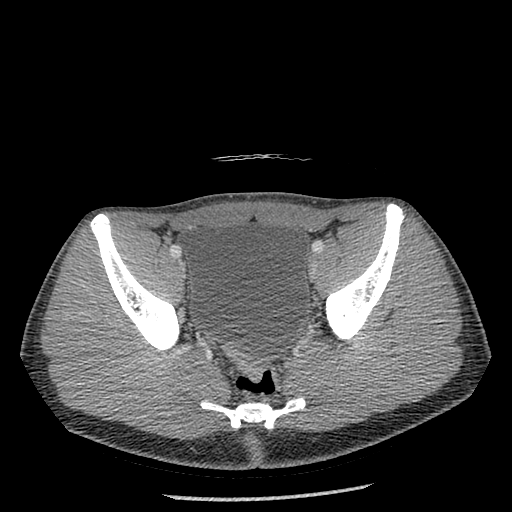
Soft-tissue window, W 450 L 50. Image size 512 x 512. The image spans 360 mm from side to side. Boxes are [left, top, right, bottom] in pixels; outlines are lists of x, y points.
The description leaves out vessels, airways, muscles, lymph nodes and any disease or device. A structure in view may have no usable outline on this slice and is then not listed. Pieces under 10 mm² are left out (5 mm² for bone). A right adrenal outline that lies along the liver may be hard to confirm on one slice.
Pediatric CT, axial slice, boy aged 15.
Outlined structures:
- Large intestine: [222, 348, 243, 363]
- Urinary bladder: outline 247,224 290,227 309,237 306,276 310,305 307,326 286,352 269,360 248,357 210,338 196,325 191,311 186,257 177,239 182,231 189,228
- Rectum: outline 250,362 271,364 276,368 279,374 280,390 275,398 251,398 237,393 233,380 234,370 237,366
- Bones: outline 99,214 107,217 117,252 136,281 173,307 177,317 178,332 175,341 168,348 160,350 150,344 121,307 108,279 98,242 90,225; outline 298,398 303,399 305,403 304,406 300,409 295,409 278,416 274,420 271,427 266,427 263,420 256,422 246,421 243,419 238,427 233,427 230,419 223,412 214,409 205,409 201,405 203,402 209,402 230,410 234,410 241,404 266,404 274,410 279,410 291,400; outline 390,204 400,208 403,218 389,280 362,327 350,338 343,339 330,325 326,314 326,300 332,293 359,277 375,259 382,243 387,207
- Skin surface: outline 229,192 289,192 320,198 387,196 412,206 453,257 485,330 489,358 469,395 445,413 377,445 336,459 287,469 213,471 181,467 117,451 71,431 39,391 24,363 21,349 28,316 59,250 79,222 99,208 165,206